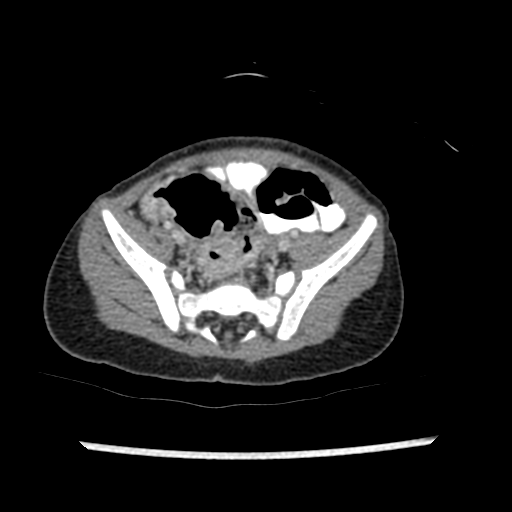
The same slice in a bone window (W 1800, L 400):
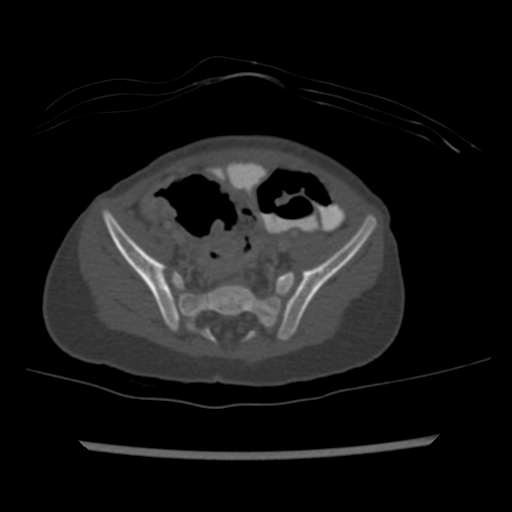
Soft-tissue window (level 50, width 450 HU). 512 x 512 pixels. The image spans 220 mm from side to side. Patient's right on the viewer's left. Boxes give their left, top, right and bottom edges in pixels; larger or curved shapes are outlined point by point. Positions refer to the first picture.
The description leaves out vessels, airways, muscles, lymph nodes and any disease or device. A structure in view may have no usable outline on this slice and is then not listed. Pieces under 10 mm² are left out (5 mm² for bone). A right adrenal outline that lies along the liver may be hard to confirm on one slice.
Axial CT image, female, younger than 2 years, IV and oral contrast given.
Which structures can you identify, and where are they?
Large intestine: outline (185, 171) (206, 172) (231, 185) (246, 198) (263, 222) (263, 250) (249, 266) (230, 277) (214, 279) (203, 273) (195, 263) (194, 247) (186, 235) (170, 221) (147, 220) (140, 210) (140, 196) (144, 192) (164, 178). Small intestine: outline (233, 161) (274, 161) (316, 173) (341, 202) (343, 224) (332, 233) (304, 233) (292, 229) (268, 235) (259, 213) (241, 189) (203, 170) (207, 164). Skeleton at outline (103, 210) (108, 210) (146, 253) (165, 265) (164, 277) (176, 308) (181, 294) (198, 296) (223, 285) (236, 284) (247, 288) (259, 300) (277, 296) (280, 308) (275, 322) (267, 327) (251, 311) (224, 315) (213, 309) (203, 309) (192, 318) (184, 315) (178, 308) (178, 325) (174, 331) (164, 321) (145, 282) (115, 246) (104, 221); left=172, top=271, right=183, bottom=289; left=201, top=328, right=215, bottom=341; left=245, top=330, right=255, bottom=339; left=276, top=272, right=294, bottom=295; outline (368, 215) (372, 215) (375, 218) (376, 225) (367, 239) (352, 258) (316, 292) (303, 312) (295, 331) (287, 339) (280, 339) (277, 335) (282, 323) (285, 305) (301, 281) (302, 271) (319, 265) (341, 248) (360, 228). Outer skin contour at outline (222, 136) (269, 136) (304, 146) (348, 170) (383, 205) (399, 258) (403, 309) (391, 342) (376, 357) (346, 371) (281, 385) (194, 383) (138, 375) (85, 361) (65, 351) (54, 340) (44, 317) (44, 288) (54, 257) (80, 215) (109, 188) (161, 156) (195, 142).